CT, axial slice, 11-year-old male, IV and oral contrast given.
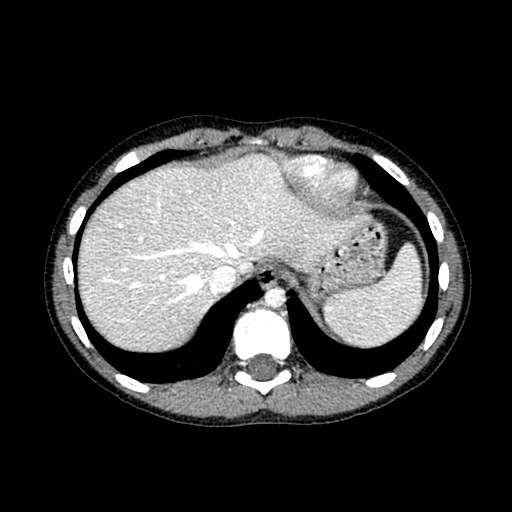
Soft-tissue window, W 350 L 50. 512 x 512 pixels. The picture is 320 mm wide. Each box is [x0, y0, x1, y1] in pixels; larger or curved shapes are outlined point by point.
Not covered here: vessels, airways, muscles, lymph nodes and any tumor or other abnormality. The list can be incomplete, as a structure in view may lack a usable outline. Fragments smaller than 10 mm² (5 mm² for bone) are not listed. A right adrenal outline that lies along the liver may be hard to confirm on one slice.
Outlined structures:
Spinal canal at [249, 355, 276, 380]. Right lung at outline 247,282 254,282 259,287 260,294 237,312 221,358 210,371 201,375 165,381 146,381 133,377 121,371 98,350 82,319 83,316 103,341 122,352 171,354 194,341 206,326 212,309; outline 165,151 174,151 178,153 176,155 169,157 163,162 130,177 112,189 105,196 102,196 106,187 119,174 134,166 137,166 150,157. Left lung: outline 358,157 368,158 400,184 424,217 437,255 437,297 435,313 427,330 405,357 384,371 349,377 323,371 303,355 292,333 289,300 296,298 317,329 330,341 354,350 376,350 398,339 416,324 426,306 432,279 430,255 420,229 371,184 360,168. Heart at outline 304,154 318,154 335,158 349,162 355,168 358,175 357,185 351,209 346,214 331,216 316,210 290,185 284,174 284,167 290,159. Esophagus: [257, 267, 278, 289]. Liver at outline 253,153 273,160 288,189 318,214 333,219 365,214 370,220 333,248 309,272 270,256 259,260 243,282 219,297 202,315 192,334 176,346 142,351 120,347 108,340 88,316 78,280 82,236 94,210 113,192 152,170 184,167 210,172. Spleen: outline 408,242 415,248 421,272 421,304 414,318 402,331 382,344 364,346 346,341 332,329 322,312 326,299 338,290 366,288 376,284 388,273 400,249. Stomach at outline 374,221 379,222 384,228 386,238 383,265 377,278 370,283 336,285 326,292 316,306 309,291 308,278 339,246. Skeleton: [63, 258, 73, 283]; outline 80,207 84,208 85,213 77,230 74,233 70,233 69,226 71,219; [72, 317, 89, 346]; outline 131,152 135,153 138,159 137,163 120,171 116,171 115,167 117,164 123,157; outline 118,374 127,376 147,386 148,389 145,392 130,389 122,385 117,380 116,375; [234, 309, 289, 359]; outline 284,370 286,370 290,374 290,377 286,381 270,388 264,394 254,387 246,386 240,383 235,378 237,373 241,371 246,373 254,381 267,382 277,377; [249, 138, 266, 146]; [366, 373, 395, 387]; outline 375,156 383,157 394,164 403,173 408,182 406,184 400,182 374,158; outline 440,318 442,320 441,328 432,343 425,349 424,344 426,335 432,324; outline 428,213 432,213 440,223 443,232 443,237 440,241 436,239 432,232 428,221; [438, 263, 449, 289]. The outer skin contour is at outline 195,114 248,122 295,116 344,122 394,145 434,182 449,205 465,242 471,270 471,295 465,321 455,342 427,379 382,407 342,421 317,425 204,427 170,421 138,409 101,387 76,364 52,325 44,295 46,252 56,220 79,180 114,146 154,124.